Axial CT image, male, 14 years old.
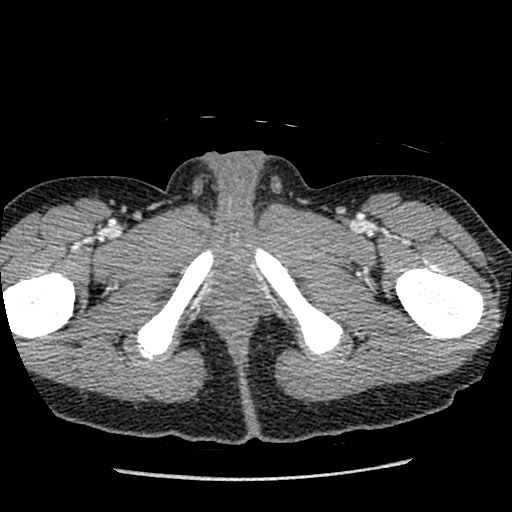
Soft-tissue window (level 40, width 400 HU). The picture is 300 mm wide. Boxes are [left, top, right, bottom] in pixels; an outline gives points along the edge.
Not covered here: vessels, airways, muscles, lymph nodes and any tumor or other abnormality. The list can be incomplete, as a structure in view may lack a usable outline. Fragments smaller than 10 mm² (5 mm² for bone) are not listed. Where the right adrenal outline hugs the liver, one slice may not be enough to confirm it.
Outlined structures:
Rectum: [227, 322, 248, 343]
Prostate: [210, 273, 259, 317]
Right proximal femur: outline 50,273 66,278 73,286 71,318 60,327 45,334 28,336 14,333 8,323 3,293 21,282
Left proximal femur: outline 413,270 425,270 457,280 478,292 483,307 475,328 463,335 440,337 421,327 406,310 396,290 398,279
Other bones: outline 207,251 211,254 213,260 208,274 183,308 167,348 151,358 144,356 138,347 140,345 137,340 139,331 166,305 188,266 203,252; outline 259,249 268,253 281,264 300,294 310,305 333,320 341,328 340,338 333,348 318,354 314,353 305,344 298,319 256,263
Skin surface: outline 239,150 279,156 315,186 377,174 431,178 462,196 510,246 510,298 497,339 480,376 447,407 432,415 384,429 354,431 294,443 248,442 235,445 106,433 67,421 53,411 24,364 1,303 1,214 7,205 28,188 57,178 122,176 161,184 189,159 210,152